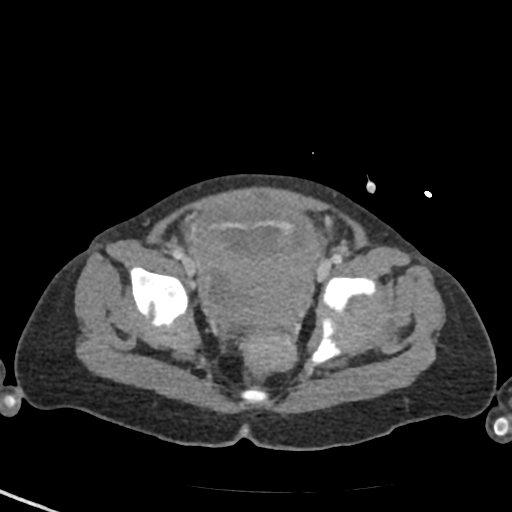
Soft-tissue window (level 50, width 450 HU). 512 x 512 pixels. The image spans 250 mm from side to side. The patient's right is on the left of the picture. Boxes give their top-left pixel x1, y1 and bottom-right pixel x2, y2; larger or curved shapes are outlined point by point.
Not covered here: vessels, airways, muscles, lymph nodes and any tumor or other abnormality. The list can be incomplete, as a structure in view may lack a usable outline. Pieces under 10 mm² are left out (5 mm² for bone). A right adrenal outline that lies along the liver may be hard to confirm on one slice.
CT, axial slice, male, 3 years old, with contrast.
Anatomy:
| Label | Position |
|---|---|
| Urinary bladder | outline [245, 200, 268, 201, 291, 208, 311, 223, 317, 236, 318, 252, 308, 300, 298, 313, 285, 321, 263, 325, 235, 323, 211, 313, 202, 300, 200, 275, 187, 240, 188, 229, 203, 213] |
| Rectum | outline [252, 332, 276, 332, 288, 336, 295, 345, 295, 358, 292, 365, 283, 371, 270, 373, 262, 377, 252, 374, 244, 360, 240, 345, 242, 338] |
| Skeleton | outline [135, 268, 170, 276, 175, 278, 182, 286, 187, 299, 185, 309, 169, 324, 157, 325, 154, 323, 155, 314, 152, 306, 146, 313, 143, 313, 138, 308, 132, 291, 132, 271]; x1=244 y1=390 x2=264 y2=400; outline [326, 321, 329, 321, 331, 324, 332, 331, 329, 335, 329, 338, 336, 347, 337, 352, 334, 355, 322, 361, 316, 361, 314, 360, 313, 356, 324, 337, 324, 323]; outline [334, 278, 365, 278, 372, 282, 373, 290, 370, 293, 355, 293, 351, 295, 347, 299, 343, 307, 338, 310, 331, 307, 324, 299, 328, 283]; x1=495 y1=420 x2=506 y2=433 |
| Outer skin contour | outline [228, 174, 283, 174, 320, 182, 364, 206, 448, 272, 473, 303, 491, 342, 497, 366, 511, 379, 510, 441, 493, 437, 476, 419, 450, 416, 410, 423, 361, 443, 313, 451, 270, 449, 247, 442, 221, 447, 180, 445, 66, 408, 27, 407, 1, 417, 1, 364, 14, 353, 40, 296, 64, 266, 111, 226, 181, 188] |